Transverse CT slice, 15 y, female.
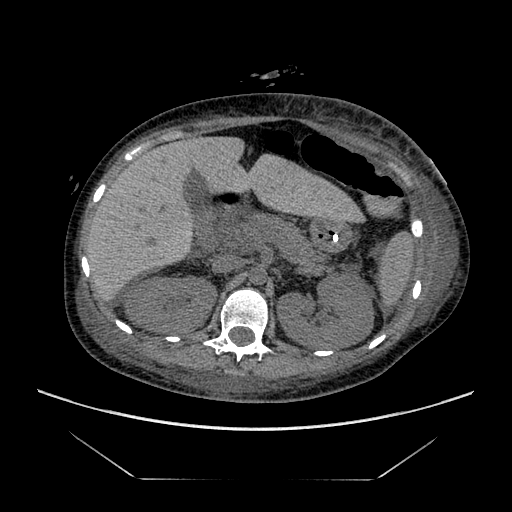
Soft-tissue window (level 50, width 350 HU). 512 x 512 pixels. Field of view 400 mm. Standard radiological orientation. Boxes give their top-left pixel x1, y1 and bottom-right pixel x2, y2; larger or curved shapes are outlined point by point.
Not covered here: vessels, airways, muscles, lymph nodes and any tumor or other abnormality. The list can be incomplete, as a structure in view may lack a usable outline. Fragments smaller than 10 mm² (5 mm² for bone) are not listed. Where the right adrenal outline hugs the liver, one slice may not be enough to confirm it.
Outlined structures:
| Label | Position |
|---|---|
| Spinal canal | outline [236, 326, 251, 329, 254, 336, 252, 342, 246, 344, 238, 344, 234, 342, 229, 337, 229, 332, 232, 328] |
| Liver | outline [204, 137, 240, 139, 243, 152, 238, 161, 246, 174, 264, 153, 305, 168, 345, 193, 361, 211, 365, 221, 356, 223, 278, 211, 264, 204, 251, 187, 246, 193, 213, 193, 208, 189, 204, 175, 192, 167, 182, 183, 182, 194, 192, 223, 188, 252, 177, 261, 136, 273, 110, 301, 103, 301, 94, 286, 89, 260, 92, 222, 103, 198, 117, 178, 147, 152, 174, 142] |
| Gallbladder | outline [193, 171, 199, 172, 202, 175, 205, 182, 206, 204, 202, 209, 196, 209, 192, 207, 187, 201, 184, 194, 185, 178, 190, 172] |
| Spleen | outline [403, 231, 408, 232, 412, 239, 411, 266, 407, 282, 401, 295, 394, 303, 387, 305, 382, 299, 380, 292, 379, 269, 384, 253, 391, 239, 398, 232] |
| Stomach | outline [314, 219, 346, 223, 351, 228, 352, 232, 352, 237, 349, 244, 345, 248, 337, 252, 325, 251, 315, 246, 311, 240, 309, 232, 309, 225] |
| Pancreas | outline [253, 211, 278, 216, 297, 226, 316, 249, 331, 257, 329, 272, 323, 276, 301, 275, 272, 243, 267, 242, 260, 250, 250, 249, 242, 244, 238, 238, 239, 225, 243, 217] |
| Duodenum | outline [220, 193, 239, 193, 242, 196, 242, 201, 235, 207, 222, 210, 216, 217, 212, 226, 212, 231, 217, 248, 212, 253, 205, 254, 200, 250, 194, 234, 195, 214, 197, 211, 204, 210, 208, 206, 210, 199, 214, 194] |
| Large intestine | outline [277, 127, 292, 131, 299, 139, 309, 132, 323, 134, 374, 160, 404, 188, 407, 201, 402, 215, 397, 219, 374, 217, 366, 209, 364, 195, 360, 191, 310, 168, 294, 154, 279, 154, 267, 149, 263, 143, 264, 134] |
| Right kidney | outline [154, 277, 197, 278, 209, 281, 217, 294, 205, 321, 196, 329, 185, 333, 154, 332, 133, 324, 126, 317, 124, 298, 137, 285] |
| Left kidney | outline [335, 273, 355, 277, 367, 290, 373, 305, 373, 325, 366, 337, 356, 343, 329, 350, 309, 349, 292, 339, 282, 328, 276, 312, 277, 299, 288, 291, 313, 298, 318, 292, 318, 284] |
| Bones | x1=82 y1=258 x2=89 y2=274; x1=94 y1=185 x2=104 y2=200; x1=117 y1=321 x2=130 y2=332; x1=126 y1=154 x2=131 y2=159; x1=168 y1=336 x2=177 y2=341; outline [239, 290, 256, 292, 265, 302, 267, 319, 261, 335, 261, 342, 267, 350, 261, 354, 257, 352, 245, 353, 238, 359, 233, 351, 216, 350, 206, 344, 206, 342, 220, 335, 222, 331, 221, 314, 223, 307, 227, 299] with a hole [236, 325, 246, 325, 251, 328, 255, 335, 254, 341, 243, 347, 235, 345, 228, 337, 228, 332]; x1=317 y1=352 x2=329 y2=355; x1=370 y1=336 x2=383 y2=347; x1=412 y1=222 x2=421 y2=235; x1=412 y1=282 x2=420 y2=297 |
| Skin surface | outline [267, 89, 334, 97, 366, 108, 397, 126, 426, 154, 444, 179, 467, 233, 469, 267, 457, 304, 435, 330, 378, 376, 337, 393, 305, 401, 232, 403, 202, 399, 159, 389, 113, 371, 82, 346, 66, 313, 64, 247, 70, 217, 82, 185, 120, 139, 154, 116, 199, 100] |